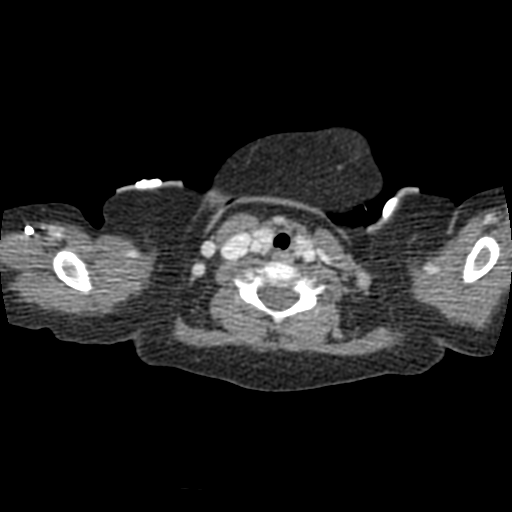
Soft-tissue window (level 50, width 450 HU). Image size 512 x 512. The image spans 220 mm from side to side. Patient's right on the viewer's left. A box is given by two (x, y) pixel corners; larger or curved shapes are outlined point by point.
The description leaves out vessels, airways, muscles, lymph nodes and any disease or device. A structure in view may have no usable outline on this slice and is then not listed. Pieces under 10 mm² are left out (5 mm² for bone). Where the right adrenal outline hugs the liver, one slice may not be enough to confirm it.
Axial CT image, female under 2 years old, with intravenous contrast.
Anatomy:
- Spinal canal: (259, 286)-(299, 309)
- Esophagus: (271, 252)-(294, 263)
- Bones: (53, 251)-(91, 292); outline (297, 284) (308, 284) (313, 289) (322, 289) (315, 295) (316, 302) (311, 308) (296, 312) (291, 315) (287, 315) (279, 320) (276, 320) (270, 313) (246, 302) (240, 296) (241, 294) (248, 297) (257, 297) (267, 309) (273, 312) (280, 312) (290, 308) (299, 300) (300, 294) (294, 289) (294, 287); (463, 237)-(499, 282)
- Skin surface: outline (332, 127) (350, 130) (365, 141) (384, 184) (390, 189) (417, 189) (455, 199) (493, 192) (510, 207) (510, 304) (497, 337) (488, 350) (475, 355) (451, 355) (413, 374) (379, 376) (311, 389) (266, 391) (155, 365) (124, 345) (85, 344) (62, 339) (20, 325) (3, 307) (1, 216) (8, 211) (29, 204) (60, 203) (93, 215) (114, 193) (134, 182) (166, 179) (200, 185) (208, 181) (236, 150) (255, 139) (281, 132)